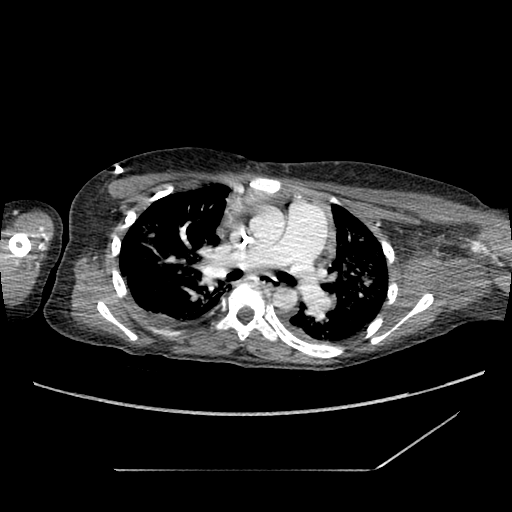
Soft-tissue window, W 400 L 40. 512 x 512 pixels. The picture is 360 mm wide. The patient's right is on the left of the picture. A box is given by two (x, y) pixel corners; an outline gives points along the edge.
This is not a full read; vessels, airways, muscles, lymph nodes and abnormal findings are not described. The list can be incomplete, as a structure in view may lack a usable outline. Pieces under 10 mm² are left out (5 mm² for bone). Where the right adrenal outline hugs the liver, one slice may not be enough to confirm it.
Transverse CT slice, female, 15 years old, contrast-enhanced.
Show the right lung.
Outline (210, 183) (227, 186) (229, 193) (216, 229) (219, 241) (197, 250) (194, 267) (200, 274) (199, 284) (210, 292) (221, 285) (222, 293) (217, 303) (194, 319) (177, 319) (144, 309) (132, 297) (120, 271) (119, 254) (125, 234) (153, 202) (175, 192).
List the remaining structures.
- Spinal canal: (238, 307)-(253, 319)
- Esophagus: outline (258, 272) (265, 272) (273, 276) (279, 281) (281, 286) (278, 289) (271, 289) (261, 284) (256, 278) (256, 274)
- Left lung: outline (334, 205) (347, 210) (371, 232) (381, 247) (387, 267) (387, 290) (376, 315) (355, 333) (338, 340) (313, 337) (291, 321) (302, 310) (306, 316) (323, 323) (336, 306) (336, 295) (325, 288) (338, 276) (335, 271) (329, 270) (336, 257) (337, 246) (332, 215)
- Thymus: (315, 200)-(331, 217)
- Skeleton: outline (16, 233) (26, 234) (30, 242) (29, 251) (24, 256) (21, 257) (15, 256) (8, 247) (10, 238); outline (99, 301) (104, 303) (112, 316) (120, 324) (136, 336) (134, 340) (131, 339) (120, 327) (105, 318) (99, 312) (97, 308); (111, 236)-(120, 255); outline (114, 270) (118, 273) (125, 286) (126, 291) (121, 296) (117, 294) (113, 285) (112, 276); (122, 211)-(135, 227); (151, 187)-(172, 200); outline (244, 283) (252, 286) (253, 290) (260, 293) (265, 307) (269, 305) (273, 307) (280, 323) (292, 335) (309, 344) (337, 348) (341, 351) (340, 353) (330, 357) (310, 355) (287, 344) (277, 334) (274, 339) (266, 337) (256, 327) (251, 329) (243, 339) (240, 338) (238, 331) (232, 326) (219, 328) (217, 326) (218, 322) (225, 318) (230, 310) (229, 297) (240, 284) with a hole (244, 304) (249, 305) (254, 310) (254, 317) (246, 326) (241, 324) (235, 317) (238, 309) with a hole (265, 311) (267, 313) (266, 319) (275, 329) (274, 332) (261, 317); outline (257, 179) (277, 181) (279, 183) (279, 188) (272, 193) (256, 189) (250, 184) (251, 182); (331, 198)-(336, 202); (367, 319)-(381, 337); (371, 332)-(389, 343); (382, 242)-(394, 262); (388, 284)-(397, 303); outline (425, 294) (431, 294) (433, 298) (432, 302) (425, 309) (411, 315) (393, 329) (415, 307)
- Outer skin contour: outline (192, 146) (224, 150) (263, 162) (345, 160) (371, 163) (438, 180) (469, 192) (484, 203) (504, 211) (510, 218) (510, 296) (503, 313) (490, 321) (460, 325) (407, 349) (329, 371) (265, 369) (226, 362) (134, 355) (113, 347) (70, 339) (56, 331) (39, 313) (23, 319) (15, 319) (8, 313) (1, 296) (0, 232) (2, 214) (11, 203) (37, 200) (65, 213) (81, 188) (113, 164) (146, 152)